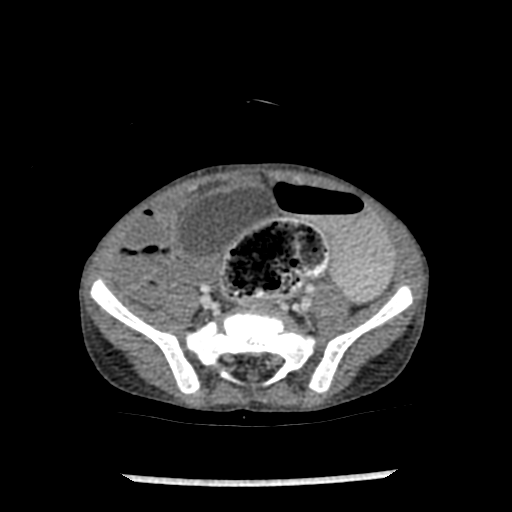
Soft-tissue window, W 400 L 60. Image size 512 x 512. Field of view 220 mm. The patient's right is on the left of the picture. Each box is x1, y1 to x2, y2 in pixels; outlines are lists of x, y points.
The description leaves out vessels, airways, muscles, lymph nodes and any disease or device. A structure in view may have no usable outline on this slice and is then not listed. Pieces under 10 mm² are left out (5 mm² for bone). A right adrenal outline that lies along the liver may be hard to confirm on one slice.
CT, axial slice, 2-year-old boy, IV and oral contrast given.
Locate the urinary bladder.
Outline [246, 183, 263, 187, 273, 200, 278, 215, 263, 220, 243, 233, 214, 261, 200, 263, 186, 259, 179, 251, 174, 236, 176, 223, 184, 209, 204, 194]; about 9.6 cm² on this slice.
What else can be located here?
Small intestine: outline [190, 186, 197, 186, 200, 193, 183, 207, 175, 219, 173, 242, 178, 253, 190, 263, 208, 265, 219, 260, 218, 279, 215, 283, 184, 283, 166, 294, 162, 307, 146, 307, 114, 283, 109, 272, 111, 256, 134, 221, 152, 202]; outline [262, 171, 323, 180, 363, 197, 386, 226, 395, 246, 396, 266, 389, 287, 365, 303, 348, 298, 328, 273, 332, 248, 321, 226, 308, 219, 283, 214, 272, 194, 260, 183, 222, 183, 233, 175]; about 29.3 cm² on this slice
Large intestine: outline [275, 217, 294, 218, 318, 227, 329, 246, 327, 266, 321, 275, 308, 278, 290, 297, 262, 304, 236, 304, 221, 289, 224, 256, 240, 237]; about 13.3 cm² on this slice
Skeleton: outline [97, 280, 101, 280, 115, 298, 137, 318, 154, 329, 168, 333, 176, 338, 183, 356, 197, 378, 199, 386, 195, 391, 185, 393, 181, 390, 165, 354, 151, 338, 109, 313, 92, 297, 92, 286]; outline [247, 313, 280, 320, 283, 326, 282, 333, 292, 332, 305, 339, 311, 338, 314, 341, 312, 352, 301, 366, 267, 384, 266, 382, 286, 362, 277, 353, 224, 352, 216, 357, 214, 363, 206, 364, 188, 347, 188, 335, 211, 322, 215, 323, 217, 333, 225, 335, 224, 320, 236, 314]; x1=221 y1=372 x2=241 y2=384; outline [403, 286, 406, 286, 410, 291, 412, 298, 411, 303, 382, 323, 359, 335, 343, 352, 327, 389, 321, 392, 312, 389, 309, 385, 310, 382, 324, 356, 328, 343, 336, 337, 350, 332, 368, 321]
Outer skin contour: outline [252, 162, 291, 164, 326, 174, 350, 190, 379, 202, 409, 229, 425, 257, 429, 276, 423, 327, 409, 360, 384, 387, 348, 403, 311, 413, 208, 413, 152, 401, 119, 389, 96, 368, 82, 335, 80, 280, 92, 251, 124, 214, 165, 184, 202, 168]